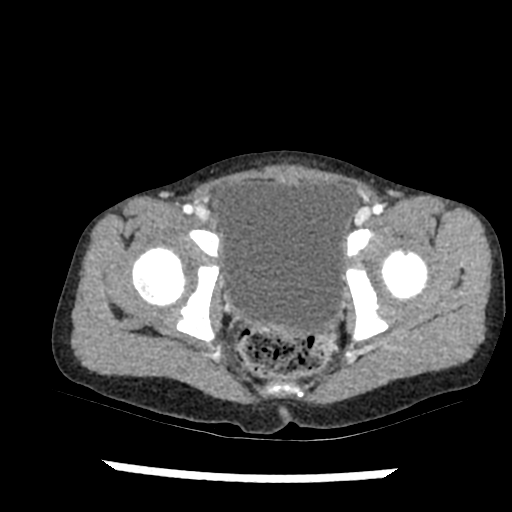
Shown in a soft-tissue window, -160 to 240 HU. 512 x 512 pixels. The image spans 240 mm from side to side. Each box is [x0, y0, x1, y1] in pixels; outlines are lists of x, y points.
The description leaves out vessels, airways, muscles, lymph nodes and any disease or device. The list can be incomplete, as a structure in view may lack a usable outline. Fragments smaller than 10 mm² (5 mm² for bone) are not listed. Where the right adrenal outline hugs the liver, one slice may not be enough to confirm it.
CT, axial slice, 6-year-old male, contrast-enhanced.
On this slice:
Right femoral head: [132, 247, 184, 306]. Urinary bladder at outline 248,180 339,181 357,192 359,206 345,241 343,306 329,328 301,331 243,319 230,310 222,278 220,237 210,198 212,192 224,184. Rectum: outline 242,321 302,333 334,331 335,346 331,361 322,371 298,379 272,380 247,373 234,360 229,344 234,325. Left femoral head at [382, 248, 428, 299]. The other bones are at outline 201,266 216,266 218,268 218,274 210,298 208,314 213,337 208,341 180,331 176,327 178,322 183,318 180,311 181,309 187,304 190,296 198,286 198,270; [190, 230, 218, 256]; [262, 385, 302, 397]; outline 349,269 363,270 365,272 370,285 375,292 376,303 378,306 375,312 388,326 383,331 360,340 354,338 356,314 346,276 346,272; [347, 229, 372, 255]. Skin surface: outline 279,150 308,152 342,160 399,184 460,202 487,221 499,244 507,300 495,343 479,376 463,389 360,425 333,430 292,427 266,434 159,415 104,397 68,378 54,356 52,328 74,251 88,225 122,200 176,181 221,160.